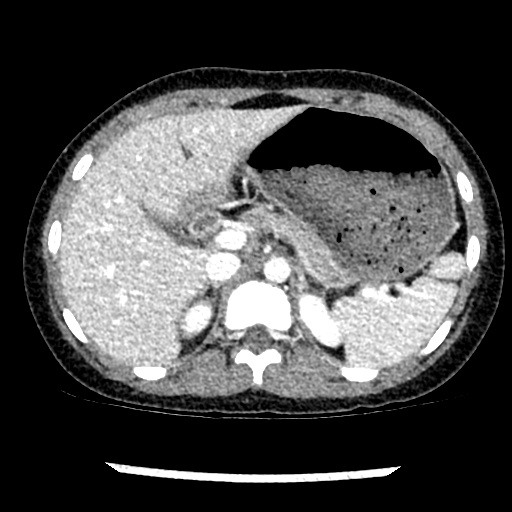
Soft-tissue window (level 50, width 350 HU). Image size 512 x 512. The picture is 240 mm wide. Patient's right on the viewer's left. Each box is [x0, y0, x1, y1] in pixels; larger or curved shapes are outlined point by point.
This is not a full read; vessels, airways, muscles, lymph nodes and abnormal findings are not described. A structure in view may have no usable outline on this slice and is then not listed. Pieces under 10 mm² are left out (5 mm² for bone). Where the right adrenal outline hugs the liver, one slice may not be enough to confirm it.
Axial CT, 7-year-old female, IV contrast given.
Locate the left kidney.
Outline 303,296 317,296 322,300 339,334 341,339 340,345 331,347 324,345 317,340 310,328 300,316 299,299; 2.9 cm².
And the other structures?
- Liver: outline 294,105 301,107 262,133 242,152 224,188 193,191 173,218 141,201 137,204 140,212 174,244 209,252 204,262 206,279 179,319 181,347 175,356 150,364 125,363 108,356 72,310 61,272 66,223 76,194 94,164 122,135 149,120 220,109; 66.4 cm²
- Gallbladder: outline 140,203 151,211 163,216 176,224 185,235 197,241 199,247 194,248 174,242 158,225 140,209; 1.6 cm²
- Stomach: outline 216,190 221,190 225,192 226,195 224,198 216,202 204,204 185,216 179,216 180,211 186,200 192,194 196,192 209,192; outline 311,105 353,110 394,122 425,142 443,163 453,191 456,228 445,245 412,275 379,282 361,282 348,277 333,265 294,220 269,202 247,176 242,163 247,150 273,127; 58.5 cm²
- Right kidney: [180, 300, 212, 339]; 2.0 cm²
- Duodenum: [187, 209, 221, 239]; 1.8 cm²
- Right adrenal gland: [200, 280, 218, 303]
- Pancreas: outline 257,207 262,207 272,213 282,214 288,217 305,233 330,264 349,281 340,284 328,280 316,271 306,252 301,247 288,243 274,234 263,231 244,219 239,218 243,213; 4.6 cm²
- Spinal canal: [246, 330, 268, 350]
- Left adrenal gland: [297, 273, 308, 292]
- Spleen: outline 452,250 463,256 464,271 457,281 455,300 431,337 419,349 388,366 374,367 347,360 344,339 331,311 333,302 342,296 399,298 436,258; 17.9 cm²
- Bones: [48, 221, 62, 253]; [63, 309, 87, 341]; [72, 154, 92, 179]; [134, 365, 165, 380]; outline 249,281 270,284 282,290 285,294 290,306 289,315 291,322 287,329 274,329 273,331 286,337 275,338 269,328 263,323 255,323 239,329 231,329 226,325 228,299 242,284; outline 242,349 246,349 256,356 268,349 274,349 280,355 281,359 276,363 269,363 264,368 261,376 261,383 258,384 253,380 252,369 245,362 237,363 235,361 236,354; [341, 369, 377, 382]; [421, 320, 450, 353]; [457, 172, 472, 202]; [465, 236, 480, 270]
- Skin surface: outline 210,66 260,70 337,68 382,76 406,86 431,103 474,149 491,180 499,204 507,251 505,274 495,313 481,341 457,372 438,388 400,403 311,417 265,413 186,413 133,405 99,395 74,379 55,358 30,310 23,275 28,221 44,179 69,142 114,102 166,74